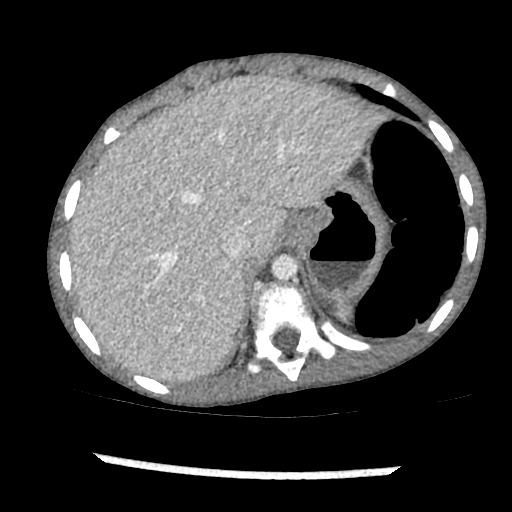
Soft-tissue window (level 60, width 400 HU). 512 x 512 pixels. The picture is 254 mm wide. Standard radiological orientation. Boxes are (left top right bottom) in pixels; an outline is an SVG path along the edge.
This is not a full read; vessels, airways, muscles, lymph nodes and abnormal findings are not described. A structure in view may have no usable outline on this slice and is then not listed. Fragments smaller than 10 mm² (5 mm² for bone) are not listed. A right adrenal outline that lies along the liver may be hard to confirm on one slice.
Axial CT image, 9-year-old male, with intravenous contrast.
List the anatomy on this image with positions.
Liver: outline M243 74H269L302 80L367 104L391 117L374 126L352 163L316 200L289 213L277 242L247 269L241 322L225 365L203 379L179 384L164 383L119 363L86 321L73 283L72 221L93 167L129 129L166 104L224 78Z; 141.7 cm²
Spinal canal: outline M281 327H292L296 329L298 332L299 337L297 344L294 348L290 350H281L274 345L272 338L273 334L276 330Z
Stomach: outline M344 176L361 180L368 188L385 220L386 244L377 269L353 299L328 302L317 295L304 258L290 245L287 236L296 213L313 206Z; 21.0 cm²
Left kidney: (329 303 354 322)
Large intestine: outline M391 119L420 124L446 155L465 212L466 240L459 278L428 324L408 337L367 341L353 332L356 305L381 267L389 241L388 219L370 184L367 145L376 127Z; 42.4 cm²
Left lung: outline M358 84L367 86L372 90L393 99L411 111L415 118H410L381 103H376L371 101L367 97H364L356 89L355 85Z; 1.5 cm²
Bones: (59 252 72 290); outline M76 181L80 182V191L76 202V207L72 215L69 218H66L64 213L65 198L69 189Z; outline M76 317L80 318L93 334L98 344V354L93 352L88 347L77 332L74 325V319Z; (104 127 119 143); (134 375 167 393); (249 365 258 371); outline M276 287L293 288L299 294L304 313L313 322L318 336L334 349L333 354L326 358L317 349L311 347L304 357L297 378L294 380H291L267 357L257 356L256 333L259 324L264 319L259 314L260 298L266 291H274Z with a hole M284 322H289L301 333L296 349L303 352L304 356L290 362L270 341V335Z; outline M327 322L338 332L354 340L362 342L366 344L368 347L362 350H352L334 343L331 341L322 328V326Z; (384 84 394 95); (428 300 452 331); (429 121 452 151); (459 174 473 205); (466 227 478 261)
Skin surface: outline M269 52L326 56L370 68L397 82L450 128L471 157L485 196V239L475 283L464 307L439 338L407 361L377 375L228 407H184L143 397L100 372L83 355L60 319L52 298L47 267L48 236L56 202L82 151L103 122L118 108L199 62Z